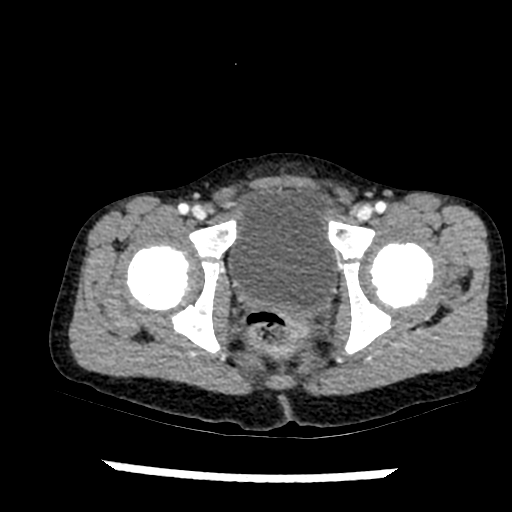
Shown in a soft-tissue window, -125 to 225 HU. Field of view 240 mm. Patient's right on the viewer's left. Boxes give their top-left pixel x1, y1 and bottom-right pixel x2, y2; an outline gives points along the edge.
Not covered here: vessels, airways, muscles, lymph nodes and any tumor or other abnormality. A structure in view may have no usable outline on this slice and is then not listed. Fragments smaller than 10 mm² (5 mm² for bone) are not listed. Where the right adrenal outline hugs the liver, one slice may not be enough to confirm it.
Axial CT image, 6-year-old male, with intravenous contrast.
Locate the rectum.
Outline [250, 306, 274, 308, 300, 316, 308, 322, 313, 331, 313, 344, 298, 357, 286, 361, 275, 360, 258, 352, 244, 339, 240, 331, 240, 317, 243, 311].
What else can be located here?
Right femoral head: outline [163, 244, 184, 254, 188, 264, 188, 276, 185, 290, 179, 302, 173, 307, 158, 309, 148, 307, 134, 297, 127, 284, 127, 275, 131, 260, 136, 253, 143, 248]
Urinary bladder: outline [256, 190, 304, 190, 321, 194, 333, 202, 327, 236, 336, 258, 337, 284, 333, 298, 323, 311, 303, 314, 258, 303, 242, 297, 234, 287, 228, 269, 228, 255, 238, 235, 236, 207, 245, 194]
Left femoral head: outline [398, 242, 414, 243, 421, 246, 430, 255, 433, 266, 429, 293, 422, 301, 406, 307, 394, 307, 383, 302, 373, 288, 371, 277, 372, 263, 379, 250, 388, 244]
Other bones: outline [204, 261, 217, 263, 220, 268, 217, 275, 212, 304, 212, 327, 219, 346, 219, 349, 215, 352, 208, 351, 194, 343, 185, 335, 176, 331, 172, 321, 173, 316, 189, 305, 193, 306, 201, 295, 205, 281, 202, 266, 202, 262]; outline [230, 220, 233, 220, 235, 222, 236, 236, 233, 242, 222, 252, 218, 258, 211, 256, 201, 256, 190, 239, 190, 234, 197, 230, 208, 228]; outline [331, 221, 367, 228, 374, 232, 371, 242, 364, 250, 361, 257, 349, 257, 344, 259, 341, 252, 333, 246, 329, 239, 328, 233, 329, 223]; outline [356, 262, 359, 263, 357, 275, 359, 286, 363, 294, 371, 304, 390, 317, 390, 327, 361, 349, 353, 353, 348, 353, 345, 347, 351, 328, 351, 308, 343, 265]
Skin surface: outline [281, 152, 321, 158, 383, 184, 456, 196, 475, 204, 489, 216, 505, 252, 510, 274, 510, 297, 491, 353, 475, 383, 457, 396, 366, 423, 331, 429, 293, 426, 252, 431, 159, 413, 104, 395, 66, 377, 51, 354, 50, 324, 70, 250, 87, 220, 101, 208, 127, 196, 185, 184, 234, 160]